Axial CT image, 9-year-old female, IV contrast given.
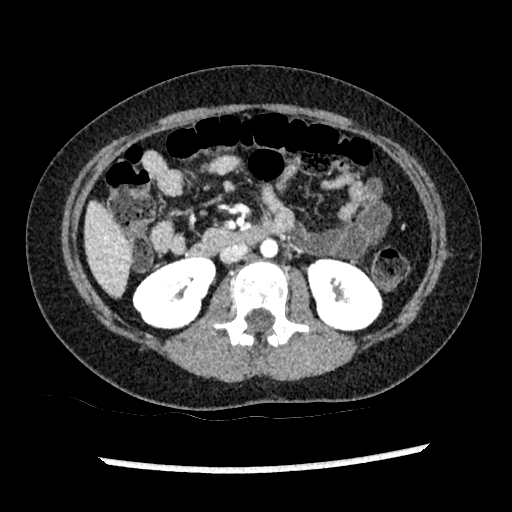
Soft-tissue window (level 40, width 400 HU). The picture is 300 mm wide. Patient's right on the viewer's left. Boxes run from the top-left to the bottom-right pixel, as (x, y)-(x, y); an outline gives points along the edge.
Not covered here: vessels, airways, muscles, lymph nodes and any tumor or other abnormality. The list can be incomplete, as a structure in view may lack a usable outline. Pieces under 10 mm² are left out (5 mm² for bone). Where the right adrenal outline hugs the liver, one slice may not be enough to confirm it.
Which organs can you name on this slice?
Vertebral canal, liver, pancreas, duodenum, small bowel, large bowel, right kidney and left kidney.
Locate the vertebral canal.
Outline (255, 308) (263, 308) (269, 311) (271, 315) (271, 322) (266, 329) (256, 330) (251, 327) (248, 320) (249, 313) (251, 310).
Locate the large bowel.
Outline (135, 143) (142, 146) (143, 152) (138, 164) (147, 171) (149, 190) (156, 204) (155, 220) (146, 227) (153, 251) (153, 262) (145, 273) (138, 273) (131, 267) (131, 244) (106, 207) (105, 171) (131, 144); outline (265, 111) (330, 124) (344, 136) (365, 137) (373, 147) (371, 161) (357, 177) (336, 167) (323, 175) (311, 175) (287, 162) (280, 151) (260, 146) (238, 146) (211, 156) (201, 152) (188, 161) (171, 157) (166, 151) (164, 139) (175, 128) (224, 113) (248, 119); outline (386, 246) (396, 249) (410, 266) (409, 272) (399, 280) (393, 289) (389, 291) (381, 289) (371, 277) (371, 269) (374, 256) (379, 249).
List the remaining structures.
Liver: outline (91, 200) (96, 201) (105, 209) (130, 248) (127, 278) (123, 291) (118, 297) (111, 295) (99, 283) (88, 262) (84, 228) (86, 209)
Pancreas: (203, 227)-(227, 236)
Duodenum: outline (257, 225) (265, 227) (267, 230) (267, 235) (255, 243) (229, 245) (211, 256) (193, 256) (189, 253) (191, 248) (203, 238) (229, 232) (242, 232)
Small bowel: outline (148, 148) (156, 150) (163, 157) (169, 168) (177, 169) (182, 173) (184, 179) (184, 184) (182, 186) (182, 195) (167, 195) (157, 186) (155, 181) (151, 177) (149, 171) (141, 163) (145, 151); outline (167, 217) (170, 218) (173, 222) (173, 230) (176, 233) (180, 233) (185, 239) (186, 250) (180, 255) (176, 255) (170, 251) (158, 254) (154, 249) (152, 243) (152, 231) (154, 226) (159, 220); outline (256, 149) (278, 152) (287, 165) (295, 166) (296, 172) (288, 180) (286, 188) (275, 193) (292, 210) (295, 220) (314, 233) (336, 229) (340, 208) (348, 202) (347, 185) (329, 190) (319, 184) (321, 181) (340, 175) (362, 181) (379, 178) (383, 187) (381, 199) (392, 213) (383, 237) (369, 245) (359, 257) (346, 258) (307, 254) (287, 234) (271, 233) (260, 220) (266, 212) (262, 184) (244, 166) (222, 174) (200, 171) (200, 167) (215, 156) (232, 154) (245, 160)
Right kidney: outline (187, 258) (207, 259) (212, 262) (215, 270) (201, 299) (198, 314) (191, 322) (177, 328) (161, 328) (147, 323) (133, 303) (133, 296) (138, 286) (158, 269)
Left kidney: outline (324, 258) (342, 261) (356, 267) (378, 290) (382, 307) (368, 326) (358, 330) (343, 331) (327, 325) (318, 315) (316, 301) (308, 280) (308, 267) (312, 262)
Bone: outline (256, 262) (267, 262) (281, 270) (287, 283) (285, 317) (290, 322) (303, 324) (309, 328) (306, 332) (293, 332) (286, 342) (276, 346) (268, 340) (268, 337) (275, 333) (272, 327) (275, 316) (265, 307) (252, 308) (244, 316) (247, 327) (242, 332) (253, 338) (250, 345) (239, 343) (233, 345) (228, 331) (224, 327) (214, 326) (230, 322) (236, 317) (234, 281) (244, 267)
Body surface (skin): outline (237, 64) (310, 70) (370, 92) (420, 126) (449, 157) (469, 189) (481, 232) (479, 274) (469, 306) (441, 348) (412, 375) (383, 393) (343, 403) (264, 403) (208, 412) (163, 407) (120, 390) (90, 370) (56, 336) (38, 306) (28, 272) (26, 224) (36, 187) (56, 154) (96, 117) (146, 88) (189, 72)